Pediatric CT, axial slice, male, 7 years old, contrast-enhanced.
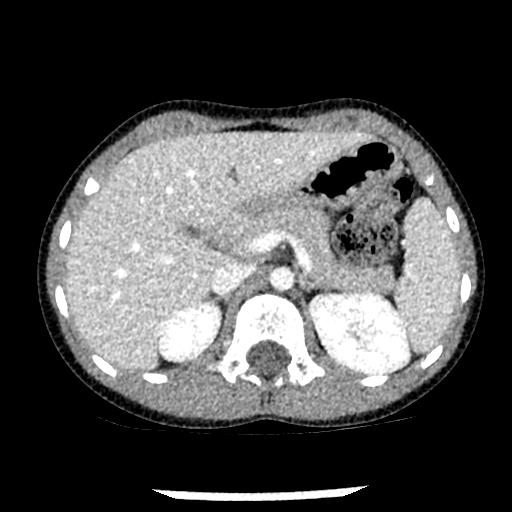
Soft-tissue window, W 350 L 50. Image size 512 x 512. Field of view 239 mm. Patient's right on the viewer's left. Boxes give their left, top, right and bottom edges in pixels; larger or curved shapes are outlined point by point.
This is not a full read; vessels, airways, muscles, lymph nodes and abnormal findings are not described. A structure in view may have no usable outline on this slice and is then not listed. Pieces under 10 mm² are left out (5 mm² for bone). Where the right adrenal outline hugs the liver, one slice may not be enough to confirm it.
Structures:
Spinal canal: outline (266, 342) (279, 346) (284, 350) (288, 358) (288, 361) (285, 365) (270, 371) (261, 371) (255, 368) (250, 363) (248, 360) (248, 354) (250, 350) (257, 344). Liver: outline (256, 130) (353, 131) (380, 139) (356, 143) (318, 166) (295, 187) (251, 196) (214, 231) (189, 223) (180, 224) (176, 231) (181, 237) (198, 240) (235, 260) (214, 271) (208, 299) (184, 304) (163, 323) (155, 346) (158, 356) (156, 367) (150, 370) (127, 369) (103, 358) (80, 334) (68, 300) (65, 257) (74, 223) (81, 211) (112, 169) (148, 142) (196, 133). Gallbladder: left=178, top=224, right=206, bottom=241. Spleen: outline (419, 196) (430, 199) (449, 229) (460, 270) (459, 293) (452, 320) (440, 340) (423, 353) (413, 351) (394, 299) (406, 251) (403, 219). The stomach is at outline (373, 141) (392, 144) (401, 158) (402, 170) (393, 179) (367, 189) (345, 209) (324, 212) (308, 205) (266, 206) (247, 212) (238, 209) (256, 196) (278, 194) (300, 187) (320, 167) (360, 144). The pancreas is at outline (276, 207) (307, 207) (319, 211) (325, 218) (333, 258) (346, 266) (364, 266) (371, 269) (390, 267) (393, 273) (391, 290) (383, 293) (322, 284) (313, 269) (308, 252) (283, 231) (267, 231) (254, 237) (249, 244) (251, 255) (247, 257) (240, 258) (233, 254) (230, 248) (245, 233) (247, 215) (256, 210). Duodenum at outline (235, 212) (239, 212) (243, 215) (245, 219) (245, 228) (238, 237) (226, 245) (219, 246) (216, 243) (215, 236) (225, 222). The small intestine is at left=325, top=214, right=335, bottom=231. The large intestine is at outline (403, 177) (413, 182) (413, 192) (411, 198) (393, 217) (398, 230) (394, 257) (373, 267) (339, 261) (331, 239) (336, 222) (351, 211) (368, 191). Right adrenal gland at left=212, top=293, right=231, bottom=305. The right kidney is at outline (204, 302) (217, 304) (222, 312) (221, 324) (211, 343) (197, 356) (187, 361) (172, 362) (165, 359) (158, 351) (158, 342) (165, 324) (182, 308) (190, 304). The left kidney is at outline (321, 293) (369, 293) (384, 297) (403, 325) (409, 346) (409, 361) (388, 373) (369, 374) (332, 358) (322, 344) (308, 310) (309, 301). The bones are at left=55, top=286, right=67, bottom=316; left=59, top=221, right=71, bottom=247; left=84, top=178, right=99, bottom=194; left=92, top=355, right=116, bottom=376; left=143, top=373, right=166, bottom=383; outline (265, 294) (282, 298) (295, 307) (303, 324) (307, 353) (323, 370) (323, 375) (316, 375) (303, 385) (297, 380) (292, 382) (288, 371) (291, 354) (283, 344) (271, 338) (252, 344) (245, 355) (248, 367) (243, 374) (246, 377) (254, 375) (259, 384) (245, 379) (240, 374) (235, 377) (235, 381) (228, 381) (218, 369) (234, 337) (240, 309) (249, 299); left=361, top=375, right=386, bottom=386; left=421, top=345, right=442, bottom=368; left=426, top=178, right=431, bottom=183; left=446, top=208, right=459, bottom=231; left=460, top=274, right=470, bottom=301. Skin surface at outline (333, 98) (366, 100) (383, 106) (406, 121) (442, 160) (469, 207) (483, 255) (483, 297) (473, 333) (452, 369) (431, 390) (404, 409) (368, 425) (346, 429) (272, 421) (230, 428) (177, 429) (136, 417) (90, 389) (57, 350) (42, 315) (37, 283) (38, 253) (46, 221) (62, 188) (83, 159) (124, 121) (162, 102) (195, 99) (274, 107).